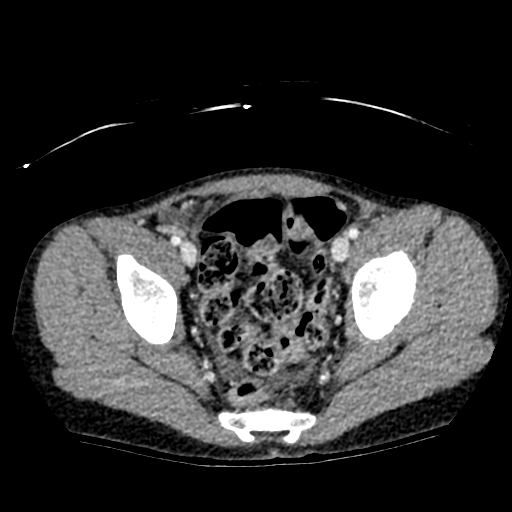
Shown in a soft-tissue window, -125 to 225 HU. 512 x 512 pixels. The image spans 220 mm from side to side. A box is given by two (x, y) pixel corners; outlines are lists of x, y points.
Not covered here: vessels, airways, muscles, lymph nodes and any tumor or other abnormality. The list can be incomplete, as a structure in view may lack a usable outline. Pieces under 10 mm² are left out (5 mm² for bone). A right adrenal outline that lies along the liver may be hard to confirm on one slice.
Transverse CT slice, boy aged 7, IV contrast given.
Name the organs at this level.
Large intestine and rectum.
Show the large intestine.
Outline (241, 193) (264, 193) (277, 197) (328, 195) (348, 215) (344, 227) (326, 247) (330, 288) (336, 303) (327, 341) (321, 349) (310, 351) (305, 359) (268, 376) (251, 373) (238, 361) (226, 357) (199, 316) (201, 295) (194, 278) (199, 250) (192, 238) (192, 230) (215, 207) with a hole (288, 251) (305, 259) (314, 271) (316, 283) (308, 292) (304, 291) (303, 280) (277, 261) (279, 253).
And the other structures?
- Rectum: (226, 378)-(268, 406)
- Skeleton: outline (123, 254) (130, 255) (140, 265) (161, 277) (175, 293) (177, 306) (174, 330) (171, 337) (164, 343) (149, 342) (131, 326) (126, 318) (117, 283) (117, 259); outline (268, 409) (287, 411) (294, 414) (309, 414) (313, 416) (315, 420) (311, 426) (303, 429) (293, 442) (288, 442) (284, 439) (290, 432) (288, 429) (272, 431) (254, 429) (249, 432) (253, 439) (251, 441) (244, 441) (233, 430) (224, 427) (218, 417) (220, 414) (226, 412) (242, 414); outline (399, 251) (407, 256) (415, 270) (413, 301) (407, 313) (388, 333) (378, 339) (371, 339) (362, 333) (355, 320) (351, 292) (353, 280) (359, 269) (370, 260)
- Outer skin contour: outline (248, 167) (310, 170) (385, 193) (432, 202) (472, 218) (494, 238) (510, 259) (507, 298) (510, 303) (483, 371) (449, 420) (412, 437) (354, 451) (290, 459) (219, 461) (171, 455) (89, 437) (70, 428) (52, 409) (28, 371) (14, 334) (14, 315) (22, 275) (39, 241) (59, 224) (85, 212) (137, 200) (209, 174)